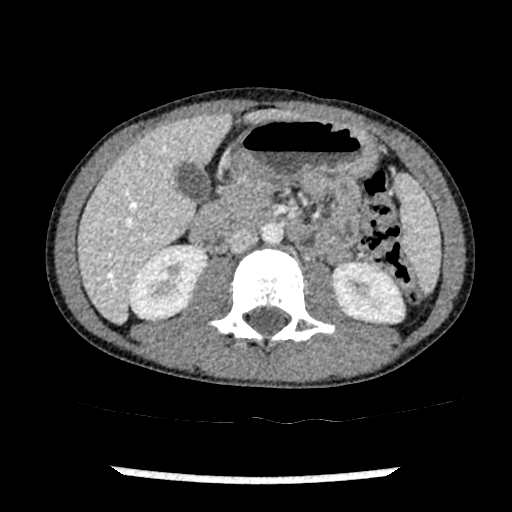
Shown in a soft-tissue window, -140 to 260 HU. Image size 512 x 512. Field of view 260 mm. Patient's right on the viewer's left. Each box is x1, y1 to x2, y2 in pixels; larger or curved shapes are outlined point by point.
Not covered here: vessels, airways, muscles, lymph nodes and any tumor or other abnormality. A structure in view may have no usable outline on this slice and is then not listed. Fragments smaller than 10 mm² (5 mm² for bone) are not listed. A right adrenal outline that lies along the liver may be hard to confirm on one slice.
Axial CT image, 9 y, boy, with intravenous contrast.
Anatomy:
| Label | Position |
|---|---|
| Liver | outline [222, 113, 232, 116, 231, 126, 207, 164, 203, 165, 190, 156, 181, 156, 174, 163, 172, 179, 175, 190, 195, 204, 191, 221, 179, 237, 158, 248, 133, 276, 128, 291, 127, 319, 120, 324, 110, 321, 89, 298, 79, 270, 78, 229, 93, 190, 113, 164, 155, 128, 183, 119]; outline [265, 108, 281, 109, 306, 116, 273, 117, 263, 119, 251, 124, 247, 123, 244, 120, 243, 118, 246, 114] |
| Right kidney | outline [182, 244, 197, 246, 207, 256, 205, 267, 195, 284, 188, 304, 181, 311, 160, 320, 148, 320, 137, 316, 130, 305, 130, 291, 136, 275, 156, 253] |
| Gallbladder | x1=175 y1=158 x2=209 y2=201 |
| Duodenum | outline [254, 211, 267, 212, 276, 216, 298, 220, 302, 224, 302, 231, 297, 238, 290, 240, 287, 236, 286, 223, 284, 221, 267, 222, 255, 230, 238, 228, 232, 233, 229, 245, 222, 253, 214, 253, 190, 240, 190, 232, 197, 225, 234, 214] |
| Small intestine | outline [234, 158, 238, 158, 254, 171, 279, 181, 270, 203, 260, 209, 239, 211, 193, 225, 192, 222, 198, 209, 203, 204, 217, 200, 222, 195, 224, 188, 229, 182]; outline [310, 171, 329, 176, 347, 176, 358, 185, 361, 192, 357, 234, 349, 248, 353, 256, 335, 265, 322, 256, 303, 253, 295, 244, 303, 234, 306, 225, 322, 224, 337, 205, 331, 193, 313, 198, 303, 190, 300, 178] |
| Stomach | outline [278, 118, 325, 120, 358, 128, 373, 139, 378, 151, 377, 162, 362, 176, 310, 169, 291, 179, 281, 179, 258, 171, 240, 157, 237, 142, 256, 124] |
| Left kidney | outline [345, 262, 374, 265, 394, 281, 405, 309, 405, 315, 401, 321, 391, 324, 372, 323, 354, 319, 342, 311, 332, 288, 332, 274, 337, 266] |
| Large intestine | outline [379, 168, 387, 172, 389, 197, 401, 229, 401, 252, 415, 277, 420, 293, 417, 303, 408, 299, 395, 279, 385, 269, 371, 261, 358, 245, 365, 211, 366, 193, 362, 183, 369, 174] |
| Spleen | outline [401, 173, 407, 174, 420, 185, 431, 203, 437, 220, 441, 243, 440, 266, 435, 285, 428, 294, 423, 291, 403, 248, 403, 226, 396, 190, 396, 179] |
| Skeleton | outline [264, 249, 279, 250, 297, 262, 303, 278, 305, 310, 315, 320, 332, 325, 334, 330, 331, 333, 317, 332, 306, 340, 298, 341, 290, 338, 274, 340, 272, 337, 292, 317, 269, 302, 241, 315, 261, 336, 260, 339, 237, 338, 230, 331, 221, 332, 211, 323, 224, 318, 231, 311, 232, 282, 240, 262, 249, 254] |
| Outer skin contour | outline [243, 87, 296, 90, 379, 112, 422, 139, 453, 178, 465, 203, 474, 240, 474, 271, 469, 295, 450, 327, 398, 368, 365, 381, 324, 388, 251, 387, 198, 381, 147, 369, 102, 351, 77, 333, 58, 308, 46, 272, 48, 225, 62, 187, 85, 154, 113, 128, 147, 110, 202, 92] |